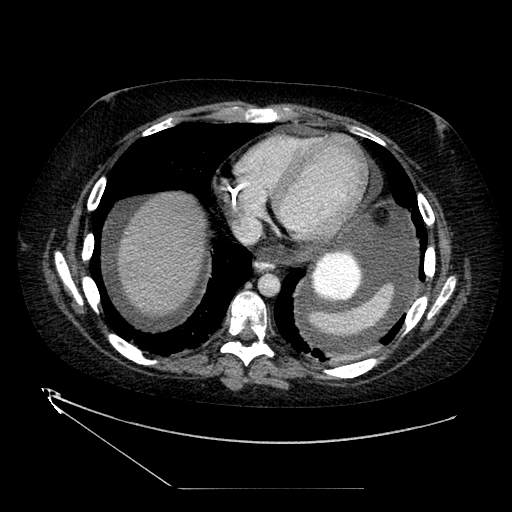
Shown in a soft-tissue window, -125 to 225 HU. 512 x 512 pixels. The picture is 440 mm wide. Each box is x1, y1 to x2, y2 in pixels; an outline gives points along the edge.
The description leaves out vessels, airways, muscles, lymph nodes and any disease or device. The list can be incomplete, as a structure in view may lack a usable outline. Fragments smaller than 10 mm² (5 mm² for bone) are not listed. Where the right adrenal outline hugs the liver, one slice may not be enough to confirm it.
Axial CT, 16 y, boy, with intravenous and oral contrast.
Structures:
Spinal canal: x1=239 y1=327 x2=255 y2=340. The right lung is at outline [189, 122, 256, 124, 262, 130, 234, 149, 217, 166, 209, 180, 207, 203, 193, 191, 179, 187, 134, 193, 112, 203, 101, 224, 98, 242, 99, 273, 105, 293, 127, 324, 134, 330, 155, 336, 181, 326, 200, 305, 212, 277, 214, 247, 217, 244, 244, 247, 251, 255, 251, 274, 235, 290, 217, 328, 208, 333, 204, 341, 195, 347, 184, 347, 161, 355, 143, 349, 133, 337, 126, 339, 119, 335, 108, 322, 100, 290, 91, 271, 90, 261, 96, 243, 93, 222, 108, 177, 119, 158, 137, 140]. The left lung is at outline [296, 268, 301, 269, 303, 274, 295, 283, 290, 294, 292, 314, 291, 318, 293, 320, 293, 325, 297, 331, 297, 334, 306, 347, 304, 350, 302, 349, 300, 351, 295, 349, 292, 346, 292, 343, 284, 338, 274, 318, 274, 305, 276, 303, 278, 295, 282, 291, 282, 283, 284, 279]; outline [370, 141, 382, 146, 399, 163, 409, 179, 415, 193, 417, 210, 421, 216, 421, 223, 424, 228, 425, 237, 423, 244, 421, 242, 420, 236, 422, 231, 417, 231, 416, 226, 412, 220, 412, 208, 410, 206, 401, 205, 395, 199, 392, 194, 392, 189, 386, 168, 384, 166, 384, 162, 369, 145, 368, 143]; x1=384 y1=328 x2=396 y2=342. Heart: outline [275, 131, 301, 136, 339, 132, 358, 142, 365, 153, 369, 176, 359, 202, 347, 220, 321, 242, 303, 244, 282, 238, 264, 238, 244, 244, 232, 230, 221, 196, 224, 180, 236, 160, 250, 146]. The esophagus is at x1=254 y1=260 x2=274 y2=271. The liver is at outline [167, 190, 185, 192, 197, 200, 205, 215, 204, 242, 199, 271, 187, 297, 168, 313, 151, 316, 139, 311, 124, 291, 119, 275, 118, 247, 128, 222, 138, 208, 154, 194]. Spleen: outline [387, 282, 393, 282, 395, 285, 391, 301, 380, 318, 374, 324, 363, 330, 346, 335, 333, 335, 316, 329, 311, 326, 306, 319, 306, 314, 310, 310, 344, 312, 355, 309, 370, 300]. The stomach is at x1=312 y1=251 x2=360 y2=300. Bones: outline [56, 252, 59, 252, 63, 257, 69, 271, 70, 277, 77, 292, 81, 297, 82, 303, 80, 305, 76, 301, 71, 290, 64, 283, 57, 270, 55, 261]; x1=82 y1=234 x2=93 y2=260; x1=82 y1=277 x2=99 y2=311; outline [101, 178, 105, 179, 105, 185, 99, 198, 99, 201, 95, 208, 88, 209, 87, 204, 90, 194, 95, 184]; outline [111, 334, 131, 344, 140, 351, 141, 355, 145, 359, 155, 360, 155, 363, 142, 364, 126, 357, 119, 352, 111, 343, 109, 339, 109, 336]; outline [168, 118, 172, 119, 171, 125, 147, 135, 143, 134, 143, 132, 148, 128]; outline [247, 291, 258, 296, 269, 313, 269, 321, 265, 327, 264, 336, 261, 341, 273, 352, 273, 355, 267, 356, 264, 353, 257, 355, 246, 365, 237, 355, 230, 352, 222, 352, 220, 349, 224, 344, 230, 341, 239, 342, 244, 347, 249, 347, 253, 343, 260, 341, 252, 328, 253, 321, 249, 317, 244, 320, 242, 328, 236, 334, 232, 334, 229, 330, 230, 319, 232, 317, 231, 305, 239, 294]; x1=245 y1=108 x2=278 y2=122; outline [366, 359, 373, 359, 375, 360, 375, 363, 367, 371, 354, 377, 337, 377, 332, 376, 324, 371, 331, 369, 332, 370, 342, 365, 360, 362]; outline [355, 127, 373, 134, 382, 140, 384, 144, 371, 139, 370, 136, 365, 137, 356, 133, 355, 132, 360, 131]; outline [424, 296, 427, 300, 427, 303, 421, 317, 416, 324, 405, 333, 405, 320, 407, 311, 418, 298]; x1=418 y1=194 x2=434 y2=224; x1=424 y1=247 x2=435 y2=276; outline [450, 277, 453, 277, 455, 280, 453, 289, 447, 299, 434, 314, 430, 318, 428, 318, 428, 313, 432, 309, 445, 283]. Skin surface: outline [181, 78, 267, 80, 365, 90, 422, 106, 452, 126, 483, 177, 497, 211, 503, 239, 501, 277, 493, 313, 477, 349, 458, 371, 417, 391, 374, 403, 346, 407, 232, 407, 153, 397, 115, 387, 75, 369, 45, 343, 26, 307, 16, 261, 18, 225, 32, 186, 60, 139, 93, 102, 122, 88].